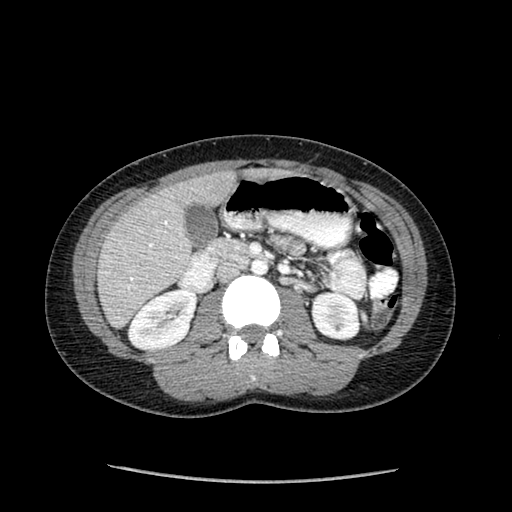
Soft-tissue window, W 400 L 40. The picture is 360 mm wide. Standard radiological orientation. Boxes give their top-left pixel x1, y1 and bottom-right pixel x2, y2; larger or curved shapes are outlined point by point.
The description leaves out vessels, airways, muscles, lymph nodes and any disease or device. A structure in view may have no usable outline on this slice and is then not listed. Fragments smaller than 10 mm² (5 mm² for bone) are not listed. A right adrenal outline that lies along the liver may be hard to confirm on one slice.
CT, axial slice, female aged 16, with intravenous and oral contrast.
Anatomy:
Liver: outline [233, 169, 237, 171, 237, 177, 217, 205, 199, 200, 191, 200, 184, 205, 181, 224, 191, 253, 177, 279, 148, 297, 125, 325, 113, 328, 104, 314, 97, 289, 98, 259, 109, 229, 132, 207, 165, 188]; x1=240 y1=168 x2=291 y2=179. The gallbladder is at x1=183 y1=202 x2=218 y2=247. Stomach: outline [290, 174, 314, 176, 346, 193, 353, 206, 354, 226, 344, 245, 336, 249, 320, 249, 269, 225, 248, 232, 230, 231, 222, 226, 220, 208, 238, 180, 264, 181]. The duodenum is at outline [222, 237, 239, 240, 247, 245, 250, 256, 248, 265, 242, 268, 231, 259, 221, 260, 215, 268, 214, 285, 210, 290, 198, 293, 194, 289, 180, 287, 178, 284, 179, 281, 193, 255]. Small intestine: x1=269 y1=234 x2=306 y2=257; outline [280, 276, 296, 276, 311, 283, 313, 285, 313, 289, 309, 291, 296, 285, 282, 285, 279, 280]; x1=322 y1=248 x2=398 y2=300; x1=359 y1=309 x2=368 y2=325. Large intestine: x1=355 y1=208 x2=397 y2=267; x1=371 y1=292 x2=399 y2=329. The right kidney is at outline [178, 289, 191, 290, 196, 296, 195, 308, 189, 321, 187, 333, 175, 344, 163, 349, 142, 350, 135, 347, 128, 337, 128, 329, 135, 315, 150, 300]. Left kidney at x1=312 y1=292 x2=358 y2=339. Bones at x1=222 y1=276 x2=280 y2=327; x1=228 y1=335 x2=247 y2=360; x1=262 y1=334 x2=279 y2=356. The skin surface is at outline [236, 134, 293, 136, 356, 154, 402, 182, 430, 214, 451, 261, 455, 310, 451, 332, 439, 358, 430, 371, 406, 392, 373, 407, 339, 413, 296, 411, 254, 403, 205, 417, 170, 417, 124, 405, 99, 393, 77, 377, 59, 355, 46, 322, 46, 274, 54, 243, 76, 205, 98, 183, 135, 160, 181, 144].